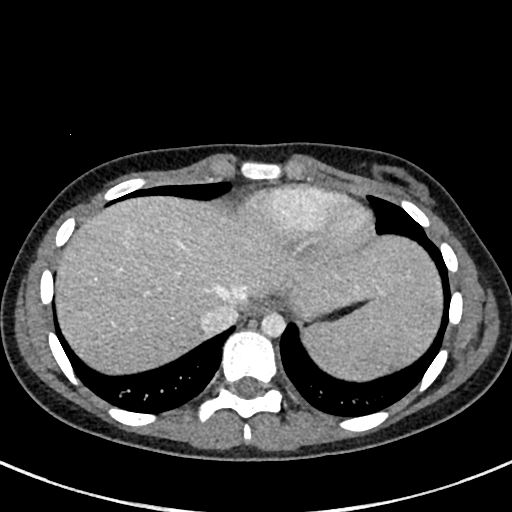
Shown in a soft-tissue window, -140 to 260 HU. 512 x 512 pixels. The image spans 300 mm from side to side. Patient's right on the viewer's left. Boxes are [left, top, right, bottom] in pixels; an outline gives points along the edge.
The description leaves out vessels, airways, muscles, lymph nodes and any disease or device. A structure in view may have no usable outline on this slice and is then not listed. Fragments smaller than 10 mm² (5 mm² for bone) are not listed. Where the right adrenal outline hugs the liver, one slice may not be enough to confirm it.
Transverse CT slice, female aged 12, with contrast.
On this slice:
[{"structure": "spinal canal", "location": ["outline 244,378 254,379 259,382 261,385 261,389 258,395 253,398 245,398 237,394 233,385 237,380"]},
{"structure": "right lung", "location": ["outline 221,334 224,339 219,365 208,383 184,403 158,412 125,409 95,393 77,375 60,340 61,336 90,369 105,376 117,377 164,366", "outline 218,183 226,183 229,185 229,188 219,195 209,199 196,199 177,195 159,194 133,195 138,191 148,190 160,186 185,186"], "area": "22.6 cm²"},
{"structure": "left lung", "location": ["outline 444,315 446,322 439,348 421,378 400,398 369,413 340,415 319,409 300,393 282,363 280,340 292,324 297,329 305,352 322,372 344,382 371,382 399,372 416,362 433,344", "outline 370,197 385,200 403,210 421,227 426,237 441,254 447,274 448,305 445,310 444,285 436,263 428,251 416,240 398,233 379,232 376,228 376,213 370,202"], "area": "25.1 cm²"},
{"structure": "heart", "location": ["outline 292,179 322,183 360,198 375,218 369,240 345,259 332,263 312,261 278,246 242,219 228,203 228,194 240,186"], "area": "29.9 cm²"},
{"structure": "esophagus", "location": ["outline 268,298 280,299 284,304 283,307 281,309 268,309 260,312 250,313 250,308 254,303"], "area": "1.3 cm²"},
{"structure": "left breast", "location": ["outline 375,162 397,165 409,171 420,180 431,192 437,204 436,206 430,207 396,185 376,178 370,170 370,166"], "area": "4.3 cm²"},
{"structure": "liver", "location": ["outline 148,196 212,202 232,213 285,254 319,265 341,263 381,235 407,238 425,251 440,281 442,311 437,331 425,349 408,362 406,329 398,313 382,299 358,301 305,321 284,296 270,295 252,301 235,323 166,363 133,373 102,373 73,350 58,323 55,301 58,264 67,242 87,219 117,202"], "area": "137.8 cm²"},
{"structure": "spleen", "location": ["outline 375,301 385,303 399,319 406,339 402,361 392,371 366,381 342,379 324,371 306,349 301,332 307,326 335,321"], "area": "20.6 cm²"},
{"structure": "bones", "location": ["outline 46,270 51,274 52,277 53,293 50,301 44,303 40,295 40,282 42,274", "outline 50,333 52,333 57,338 69,361 76,383 72,382 67,377 56,361 49,345", "outline 70,218 72,218 74,221 73,230 64,243 61,245 57,245 55,239 57,231 61,225", "outline 133,179 140,179 144,182 141,186 136,189 118,197 112,199 105,198 106,193 111,188 122,182", "outline 111,409 119,409 140,414 149,414 152,415 154,419 153,421 143,425 128,425 114,418 109,412", "outline 222,389 246,400 262,397 270,390 276,390 281,395 280,407 275,412 257,411 248,417 240,415 231,407 221,407 216,409 204,421 202,421 200,419 201,406 207,401 216,398", "outline 241,332 253,332 263,336 270,343 273,351 275,372 267,382 251,375 243,375 233,381 229,381 226,378 223,366 224,348 232,336", "outline 247,163 277,166 279,172 275,177 272,178 253,178 246,175 242,169 243,166", "[244, 425, 250, 439]", "outline 380,412 386,413 387,416 376,426 369,429 353,431 348,430 340,425 342,422 346,420", "outline 404,201 409,202 417,207 428,219 428,225 423,226 415,220 402,206 402,202", "outline 442,350 446,352 446,359 442,368 432,382 427,387 421,390 420,388 422,380 426,371 436,356", "outline 444,243 447,244 455,254 457,260 457,268 455,271 450,270 444,261 440,248", "outline 456,292 459,293 462,298 462,312 459,321 457,323 453,323 450,321 449,310 452,296"]},
{"structure": "skin surface", "location": ["outline 284,142 318,142 387,152 420,167 448,192 510,282 510,362 491,386 458,414 416,435 365,451 286,462 227,463 153,453 89,435 44,410 19,383 1,352 0,298 1,287 25,238 52,200 88,170 127,154 203,144"]}]